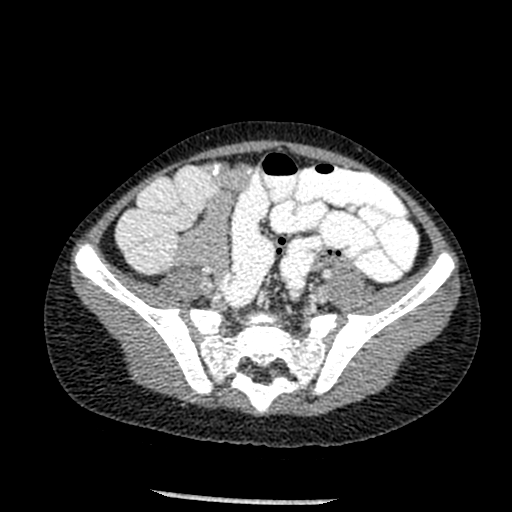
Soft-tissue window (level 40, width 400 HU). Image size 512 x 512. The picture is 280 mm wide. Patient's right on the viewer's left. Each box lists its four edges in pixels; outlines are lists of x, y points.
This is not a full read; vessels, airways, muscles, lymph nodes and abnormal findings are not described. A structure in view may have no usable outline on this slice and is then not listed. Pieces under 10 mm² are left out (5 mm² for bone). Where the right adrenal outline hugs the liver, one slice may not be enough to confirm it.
Pediatric CT, axial slice, 8-year-old female, IV and oral contrast given.
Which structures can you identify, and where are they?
Small intestine: outline (275, 152) (322, 161) (344, 169) (362, 170) (384, 181) (413, 216) (418, 246) (411, 268) (395, 282) (378, 283) (341, 248) (323, 243) (301, 290) (293, 294) (287, 292) (274, 275) (260, 293) (241, 305) (233, 305) (203, 269) (182, 268) (146, 275) (125, 261) (116, 243) (114, 226) (120, 215) (134, 206) (137, 196) (150, 182) (193, 164) (212, 180) (224, 186) (234, 186) (263, 156). Large intestine: left=204, top=159, right=252, bottom=190; outline (326, 246) (336, 247) (345, 258) (340, 261) (327, 264) (317, 272) (314, 270) (314, 264) (318, 255). The skeleton is at outline (87, 244) (113, 277) (145, 304) (157, 309) (177, 308) (179, 310) (177, 315) (185, 324) (203, 372) (211, 383) (209, 391) (199, 393) (189, 384) (174, 354) (153, 326) (78, 268) (75, 257) (81, 247); outline (193, 309) (210, 310) (219, 315) (215, 336) (236, 338) (253, 324) (252, 317) (263, 314) (278, 320) (278, 328) (287, 334) (293, 344) (295, 340) (304, 346) (309, 343) (306, 340) (313, 318) (327, 314) (336, 317) (335, 327) (320, 340) (324, 344) (323, 359) (311, 378) (289, 392) (279, 393) (260, 411) (245, 392) (232, 385) (239, 373) (254, 384) (263, 386) (270, 386) (277, 378) (284, 378) (290, 383) (298, 383) (301, 379) (281, 357) (272, 357) (265, 364) (248, 355) (239, 358) (235, 371) (219, 379) (211, 372) (201, 353) (202, 334) (190, 318); outline (443, 253) (451, 258) (454, 266) (438, 288) (413, 309) (372, 335) (349, 360) (330, 388) (321, 393) (316, 392) (315, 388) (328, 353) (336, 335) (348, 322) (348, 314) (369, 316) (387, 309) (407, 294). Outer skin contour at outline (256, 120) (312, 124) (357, 142) (391, 165) (418, 190) (455, 236) (467, 262) (479, 305) (477, 347) (469, 368) (452, 393) (415, 421) (372, 439) (335, 447) (278, 449) (212, 443) (120, 423) (93, 413) (73, 400) (58, 381) (46, 348) (44, 304) (58, 256) (75, 228) (115, 188) (174, 144) (216, 126).